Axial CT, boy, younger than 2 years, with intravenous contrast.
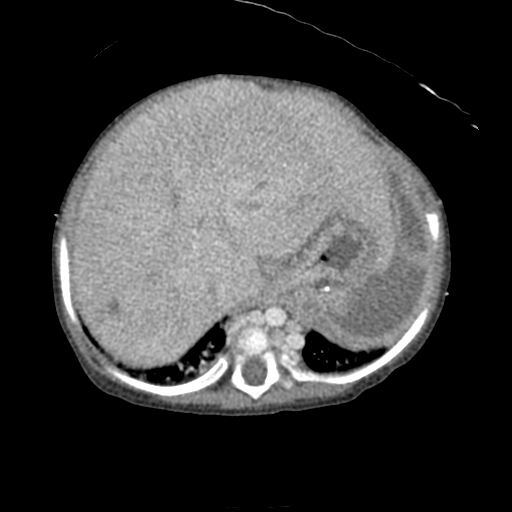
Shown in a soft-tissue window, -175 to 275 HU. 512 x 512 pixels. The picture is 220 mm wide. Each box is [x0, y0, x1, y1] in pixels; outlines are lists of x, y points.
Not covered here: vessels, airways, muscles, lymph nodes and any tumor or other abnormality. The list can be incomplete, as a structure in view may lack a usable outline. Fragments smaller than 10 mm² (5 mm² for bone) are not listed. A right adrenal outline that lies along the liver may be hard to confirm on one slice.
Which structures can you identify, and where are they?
The spinal canal is at [242, 358, 266, 384]. The right lung is at [147, 366, 181, 380]; outline 214,327 217,327 223,331 223,345 216,351 204,349 199,354 196,362 184,360 184,357 187,353 201,338. Left lung at outline 311,331 319,333 330,342 347,350 353,352 373,351 376,355 368,361 345,370 327,372 315,371 306,364 302,357 302,350 306,336. Liver at outline 221,81 254,84 269,94 294,92 311,98 345,118 371,142 383,160 391,185 389,207 394,235 393,261 388,269 377,270 372,265 376,244 370,231 353,216 342,211 332,212 316,225 299,249 262,257 257,263 263,279 261,291 223,312 179,357 156,365 130,363 100,343 80,312 73,265 74,230 80,205 103,156 128,126 177,94. The spleen is at outline 388,162 410,184 425,216 432,242 432,273 427,293 405,329 387,341 364,344 347,339 312,319 305,312 303,302 307,294 323,294 345,286 368,263 379,273 392,268 397,246 391,208 393,185. Stomach: outline 336,213 358,222 371,237 373,254 363,268 352,279 331,290 306,292 297,296 267,293 262,260 287,256 304,249 316,228. Bones at outline 62,239 65,241 67,251 70,293 69,295 75,319 74,320 72,319 66,308 62,294 60,275 60,247; outline 220,358 224,358 227,365 223,372 214,381 197,390 182,394 162,395 154,393 131,385 114,374 114,372 117,372 129,378 154,386 178,386 191,382 202,376 210,370 218,362; outline 267,352 270,352 273,355 279,377 257,397 253,397 247,392 237,387 232,381 232,376 238,363 237,359 238,356 241,356 243,358 239,361 239,363 240,373 244,383 249,386 261,386 264,384 267,376 267,363 263,357; [240, 328, 267, 354]; outline 425,309 427,311 423,323 403,348 381,366 353,381 345,383 332,383 322,380 299,380 295,378 290,369 282,363 282,355 285,354 291,361 294,362 290,366 294,370 302,373 310,373 324,378 341,377 352,374 374,363 387,353 402,338; [283, 380, 292, 388]; [426, 214, 438, 239]. The skin surface is at outline 213,74 249,74 298,80 341,95 418,166 441,200 449,229 451,263 445,300 435,325 409,360 350,400 312,409 242,416 183,413 142,406 113,396 97,386 82,368 62,329 52,287 52,235 62,198 80,162 104,128 141,98 169,85.